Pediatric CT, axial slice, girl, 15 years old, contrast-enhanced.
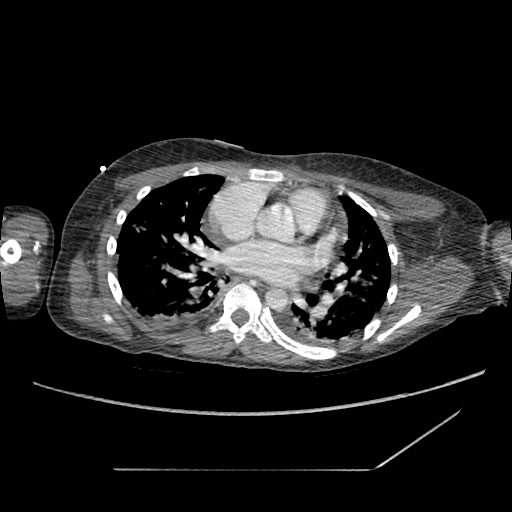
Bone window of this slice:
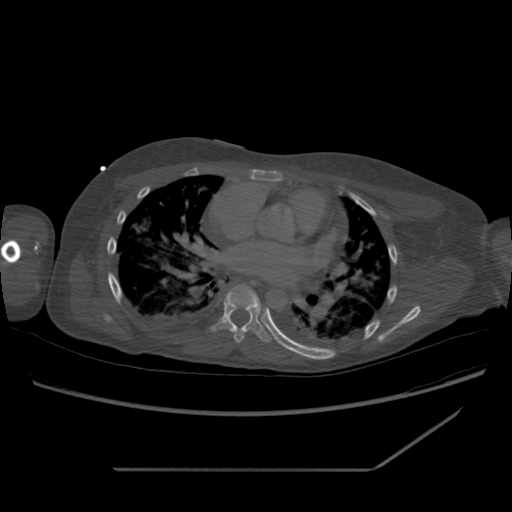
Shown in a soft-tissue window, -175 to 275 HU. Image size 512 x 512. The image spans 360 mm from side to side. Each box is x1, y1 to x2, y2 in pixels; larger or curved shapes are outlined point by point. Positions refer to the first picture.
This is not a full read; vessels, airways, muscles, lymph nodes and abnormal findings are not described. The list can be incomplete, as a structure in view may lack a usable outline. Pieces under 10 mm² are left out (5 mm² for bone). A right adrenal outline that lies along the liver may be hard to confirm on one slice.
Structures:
Right lung: outline [201, 174, 215, 174, 223, 178, 200, 220, 199, 229, 209, 244, 198, 235, 193, 241, 185, 234, 178, 240, 195, 256, 189, 270, 181, 275, 191, 282, 200, 273, 210, 277, 208, 281, 188, 289, 191, 301, 197, 303, 206, 296, 208, 302, 191, 312, 143, 315, 126, 298, 118, 279, 116, 247, 122, 225, 128, 214, 152, 190, 179, 178]
Right breast: x1=138 y1=138 x2=204 y2=158
Heart: outline [246, 181, 302, 184, 334, 195, 347, 220, 346, 239, 337, 262, 323, 275, 302, 281, 269, 279, 226, 262, 210, 242, 204, 218, 211, 200, 221, 188]
Spinal canal: x1=232 y1=310 x2=248 y2=323
Esophagus: x1=256 y1=279 x2=273 y2=289
Left lung: outline [343, 197, 361, 207, 375, 222, 387, 248, 390, 278, 385, 299, 370, 320, 362, 328, 334, 338, 319, 335, 316, 327, 319, 322, 330, 321, 328, 318, 331, 307, 347, 293, 348, 285, 357, 279, 356, 275, 345, 277, 348, 266, 343, 256, 348, 239, 348, 218, 341, 200]
Left breast: x1=334 y1=154 x2=389 y2=173
Bones: x1=1 y1=239 x2=21 y2=264; x1=104 y1=315 x2=111 y2=321; x1=106 y1=236 x2=116 y2=254; outline [109, 272, 115, 277, 121, 290, 121, 297, 119, 303, 116, 301, 109, 287, 107, 280]; x1=117 y1=210 x2=125 y2=224; x1=137 y1=186 x2=150 y2=199; x1=184 y1=167 x2=198 y2=175; outline [239, 284, 245, 284, 256, 294, 261, 307, 270, 313, 277, 327, 290, 339, 311, 347, 331, 349, 335, 354, 325, 359, 313, 359, 300, 355, 278, 343, 265, 326, 263, 328, 271, 338, 269, 341, 263, 341, 250, 329, 244, 333, 244, 337, 239, 342, 234, 339, 234, 334, 226, 327, 211, 331, 210, 328, 218, 322, 224, 313, 223, 303, 225, 295] with a hole [239, 306, 242, 306, 250, 315, 249, 320, 240, 328, 230, 318, 231, 313]; x1=250 y1=169 x2=282 y2=181; outline [349, 192, 359, 196, 364, 200, 376, 212, 376, 214, 372, 215, 357, 203, 350, 196]; x1=364 y1=320 x2=379 y2=339; outline [416, 305, 420, 307, 420, 311, 416, 317, 397, 327, 381, 341, 378, 341, 377, 337, 380, 334, 393, 327]; x1=387 y1=285 x2=397 y2=303; x1=388 y1=244 x2=398 y2=264
Skin surface: outline [176, 138, 218, 140, 262, 154, 335, 152, 364, 156, 457, 192, 472, 201, 488, 218, 510, 225, 510, 294, 501, 304, 457, 319, 401, 351, 351, 367, 316, 373, 241, 369, 151, 353, 128, 353, 74, 337, 44, 312, 22, 319, 12, 317, 1, 296, 0, 237, 4, 212, 12, 206, 28, 206, 59, 226, 85, 188, 108, 165, 148, 144]